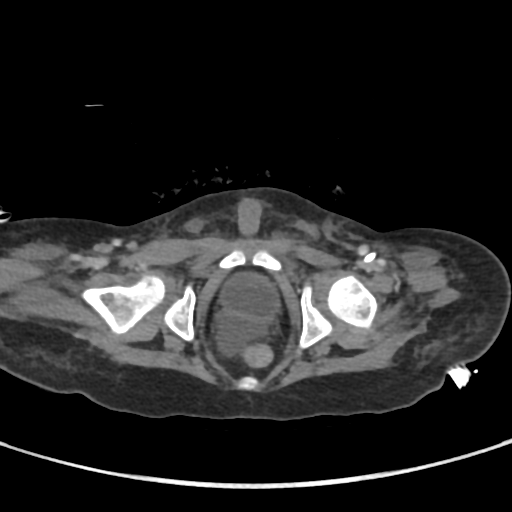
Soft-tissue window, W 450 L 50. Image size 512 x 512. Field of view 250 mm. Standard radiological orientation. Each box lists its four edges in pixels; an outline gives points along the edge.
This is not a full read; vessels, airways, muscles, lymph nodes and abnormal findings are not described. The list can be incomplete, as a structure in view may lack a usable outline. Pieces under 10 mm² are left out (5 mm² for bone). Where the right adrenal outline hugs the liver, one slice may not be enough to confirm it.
Pediatric CT, axial slice, boy, 2 years old, contrast given.
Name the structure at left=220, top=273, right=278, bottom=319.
Bladder.
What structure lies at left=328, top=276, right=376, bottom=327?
Upper left femur.
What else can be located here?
- Rectum: left=243, top=343, right=273, bottom=368
- Upper right femur: outline (145, 276) (156, 276) (162, 281) (164, 286) (163, 298) (123, 333) (114, 332) (108, 322) (83, 297) (83, 293) (91, 288) (132, 288)
- Remaining bones: outline (188, 287) (191, 289) (195, 297) (191, 323) (193, 329) (193, 336) (191, 339) (188, 340) (184, 339) (176, 333) (166, 323) (164, 318) (167, 311) (184, 296) (184, 292); left=220, top=251, right=244, bottom=268; left=242, top=378, right=255, bottom=387; left=253, top=252, right=280, bottom=270; outline (306, 287) (310, 288) (311, 305) (330, 324) (331, 330) (326, 335) (312, 344) (302, 347) (300, 345) (300, 338) (303, 329) (301, 299) (304, 289)
- Body surface (skin): outline (256, 187) (288, 190) (326, 210) (380, 231) (438, 228) (479, 242) (510, 269) (510, 319) (486, 351) (454, 367) (443, 377) (436, 391) (402, 411) (387, 415) (349, 414) (299, 421) (144, 417) (111, 411) (76, 395) (44, 391) (1, 373) (1, 216) (15, 219) (83, 218) (126, 225) (152, 218) (209, 194)